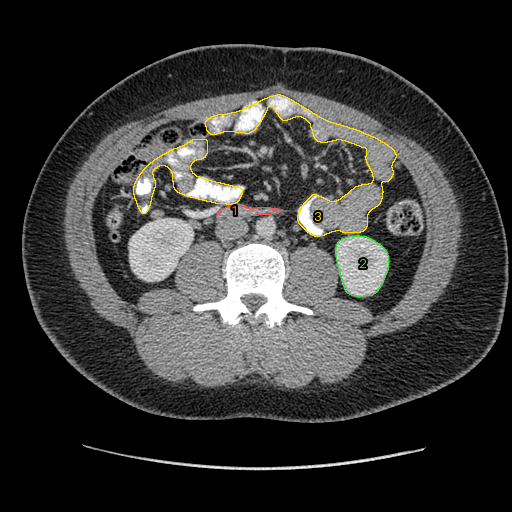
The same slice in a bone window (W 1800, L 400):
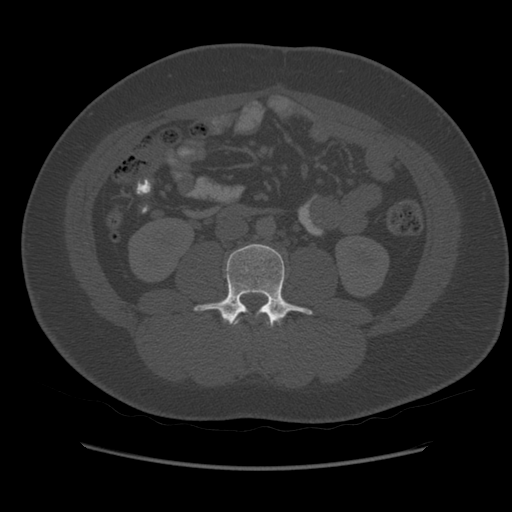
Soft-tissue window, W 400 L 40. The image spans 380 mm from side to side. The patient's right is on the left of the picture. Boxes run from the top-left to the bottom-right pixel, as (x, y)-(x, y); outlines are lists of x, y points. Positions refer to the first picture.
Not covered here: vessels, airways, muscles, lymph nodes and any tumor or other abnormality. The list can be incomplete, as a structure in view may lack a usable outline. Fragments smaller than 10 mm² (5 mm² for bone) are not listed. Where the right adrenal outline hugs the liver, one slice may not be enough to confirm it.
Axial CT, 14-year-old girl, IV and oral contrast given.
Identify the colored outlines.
1: duodenum
2: left kidney
3: small bowel
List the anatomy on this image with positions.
Large bowel: outline (114, 205) (121, 208) (121, 232) (117, 241) (113, 243) (110, 240) (105, 220) (108, 212); outline (195, 122) (201, 122) (208, 127) (208, 130) (203, 136) (194, 136) (170, 146) (124, 183) (113, 183) (109, 180) (110, 176) (125, 157) (143, 139) (157, 131); outline (403, 199) (411, 200) (421, 207) (422, 226) (419, 230) (414, 233) (407, 235) (396, 235) (388, 231) (386, 227) (386, 215) (390, 207) (395, 202). The right kidney is at outline (170, 218) (180, 219) (191, 227) (193, 230) (191, 243) (168, 276) (155, 281) (144, 281) (134, 273) (130, 265) (128, 255) (130, 239) (138, 229) (146, 224). The small bowel is at outline (192, 139) (207, 140) (207, 153) (205, 157) (197, 159) (191, 164) (192, 172) (208, 180) (240, 187) (242, 194) (239, 200) (231, 204) (215, 203) (179, 193) (173, 187) (171, 171) (166, 166) (160, 165) (152, 172) (155, 187) (150, 205) (147, 211) (142, 213) (133, 194) (133, 186) (139, 174) (157, 157); outline (277, 94) (328, 121) (373, 136) (394, 150) (393, 174) (388, 181) (381, 183) (381, 201) (368, 213) (367, 226) (363, 231) (336, 230) (314, 236) (298, 223) (297, 215) (312, 194) (335, 201) (355, 186) (372, 181) (364, 147) (340, 139) (317, 141) (304, 118) (296, 116) (282, 120) (271, 105) (249, 133) (224, 131) (210, 134) (206, 130) (205, 121) (211, 116) (241, 110). Duodenum: outline (232, 205) (241, 205) (251, 209) (257, 207) (270, 207) (277, 208) (281, 211) (277, 213) (258, 215) (218, 214) (218, 212) (221, 209). The left kidney is at outline (358, 235) (374, 240) (386, 250) (388, 255) (387, 272) (380, 287) (372, 295) (356, 296) (347, 293) (338, 269) (335, 254) (337, 242) (342, 238). Bone at outline (256, 243) (274, 249) (283, 260) (285, 269) (281, 290) (283, 299) (289, 304) (307, 308) (312, 312) (307, 314) (290, 310) (279, 323) (275, 321) (271, 326) (267, 323) (269, 320) (265, 313) (257, 313) (267, 298) (262, 293) (255, 292) (240, 296) (240, 301) (247, 311) (238, 314) (236, 317) (238, 321) (235, 324) (224, 321) (217, 309) (195, 311) (194, 307) (198, 304) (218, 302) (227, 295) (225, 269) (229, 255) (241, 247). Body surface (skin) at outline (215, 44) (317, 47) (361, 56) (411, 82) (455, 123) (489, 181) (510, 253) (510, 287) (499, 332) (487, 354) (470, 371) (422, 397) (340, 421) (306, 423) (261, 417) (180, 419) (150, 413) (114, 397) (83, 376) (57, 350) (34, 313) (22, 262) (24, 216) (42, 166) (77, 116) (116, 83) (177, 52).